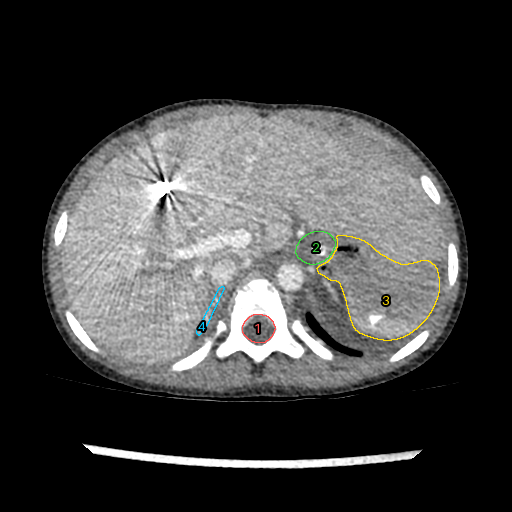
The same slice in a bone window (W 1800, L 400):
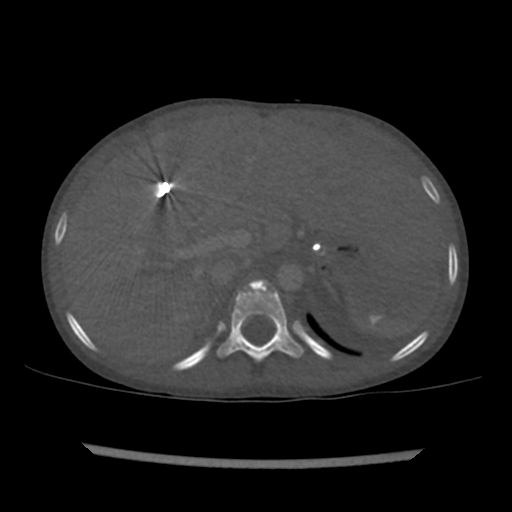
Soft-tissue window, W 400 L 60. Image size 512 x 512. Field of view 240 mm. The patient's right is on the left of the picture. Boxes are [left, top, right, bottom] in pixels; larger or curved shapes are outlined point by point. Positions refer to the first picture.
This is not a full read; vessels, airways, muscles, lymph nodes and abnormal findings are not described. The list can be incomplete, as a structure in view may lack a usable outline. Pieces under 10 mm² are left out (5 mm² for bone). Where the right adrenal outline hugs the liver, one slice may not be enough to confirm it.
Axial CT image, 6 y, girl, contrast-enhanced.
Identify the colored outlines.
1: spinal canal
2: esophagus
3: stomach
4: right adrenal gland
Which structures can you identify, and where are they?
Spinal canal at [242, 314, 275, 342]. Esophagus at [295, 231, 335, 264]. The liver is at outline 234,113 253,113 263,117 275,115 317,127 337,127 381,148 416,178 429,197 443,232 443,259 438,265 426,257 401,261 385,254 363,237 298,223 280,249 270,252 257,250 241,258 223,257 213,264 209,273 213,288 188,345 179,355 157,363 136,363 116,358 102,349 88,333 65,290 62,252 76,202 106,163 130,145 185,122. Stomach at outline 337,235 364,240 401,264 428,260 435,265 439,277 438,296 431,312 416,329 391,340 373,338 355,330 340,284 318,273 316,268 332,256 337,246. Right adrenal gland at outline 221,286 223,286 224,289 219,300 205,329 198,335 196,333 196,329 208,309 218,288. Left adrenal gland: [321, 277, 341, 305]. Skeleton: [54, 214, 67, 242]; [67, 314, 95, 349]; [174, 342, 210, 370]; outline 258,279 267,281 277,291 288,325 290,327 294,322 299,322 310,337 329,351 331,356 328,359 315,353 291,329 292,337 303,350 297,357 278,350 272,351 259,361 241,350 224,356 218,355 218,348 230,332 230,321 237,293 250,281 with a hole 255,313 264,314 275,326 274,334 261,345 248,341 241,331 244,322; [392, 332, 427, 361]; [422, 177, 439, 202]; [448, 245, 458, 282]. Outer skin contour: outline 208,98 316,104 354,110 392,126 430,160 451,191 461,216 467,247 467,282 452,329 427,360 383,383 324,397 198,400 143,391 114,382 90,369 74,354 54,322 42,275 44,231 56,194 75,165 118,128 164,106.